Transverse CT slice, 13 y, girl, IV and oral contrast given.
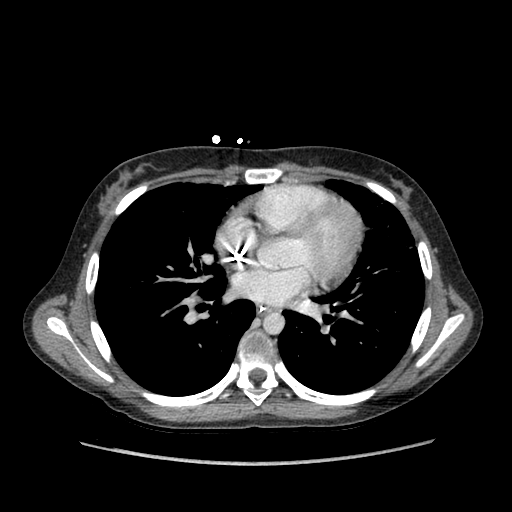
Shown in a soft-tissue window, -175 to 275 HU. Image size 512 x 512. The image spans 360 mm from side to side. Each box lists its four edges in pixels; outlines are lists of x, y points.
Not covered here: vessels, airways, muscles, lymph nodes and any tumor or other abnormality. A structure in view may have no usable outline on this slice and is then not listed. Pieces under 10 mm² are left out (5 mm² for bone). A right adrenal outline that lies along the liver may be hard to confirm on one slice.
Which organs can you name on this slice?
Spinal canal, right lung, left lung, heart, esophagus, right breast and left breast.
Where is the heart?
Outline (292, 182) (317, 184) (345, 198) (361, 218) (361, 246) (346, 274) (328, 289) (288, 300) (255, 297) (237, 288) (227, 275) (216, 251) (216, 232) (227, 213) (250, 194) (275, 184).
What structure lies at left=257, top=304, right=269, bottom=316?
Esophagus.
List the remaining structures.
- Spinal canal: left=249, top=368, right=265, bottom=383
- Right lung: outline (177, 182) (224, 187) (259, 186) (225, 211) (215, 229) (211, 249) (198, 257) (201, 265) (218, 265) (225, 272) (227, 282) (221, 304) (249, 300) (255, 307) (255, 315) (237, 343) (229, 368) (216, 383) (187, 395) (165, 395) (140, 385) (118, 363) (98, 321) (94, 295) (100, 251) (113, 223) (146, 192) with a hole (189, 242) (194, 250) (193, 257) (186, 250) with a hole (202, 273) (211, 277) (201, 284) (159, 279) (188, 278) with a hole (195, 290) (205, 300) (197, 309) (207, 310) (210, 315) (188, 325) (183, 321) (187, 308) (178, 303)
- Left lung: outline (330, 180) (361, 186) (396, 209) (413, 239) (410, 247) (417, 251) (423, 275) (423, 304) (404, 352) (379, 380) (350, 393) (327, 393) (305, 385) (288, 370) (278, 347) (278, 337) (286, 326) (285, 311) (314, 320) (319, 332) (327, 335) (333, 346) (336, 338) (330, 329) (337, 320) (342, 318) (356, 324) (364, 323) (342, 308) (344, 301) (318, 301) (347, 279) (364, 249) (366, 234) (372, 229) (348, 199) (327, 185) with a hole (358, 276) (362, 283) (357, 292) (362, 295) (349, 303) (349, 291); left=325, top=316, right=333, bottom=323
- Right breast: outline (153, 152) (171, 152) (178, 157) (178, 164) (172, 169) (149, 177) (125, 189) (100, 217) (95, 219) (87, 214) (86, 202) (89, 196) (111, 171) (132, 158)
- Left breast: outline (364, 165) (382, 165) (403, 174) (416, 186) (419, 191) (423, 202) (423, 209) (421, 211) (417, 211) (414, 209) (407, 200) (397, 191) (366, 173) (363, 169)
- Skeleton: outline (50, 317) (56, 317) (65, 324) (68, 333) (79, 348) (80, 352) (94, 366) (107, 374) (112, 379) (112, 381) (108, 381) (96, 373) (74, 348) (70, 340) (65, 336) (57, 334) (50, 329) (47, 324) (47, 320); left=85, top=254, right=98, bottom=292; outline (92, 322) (98, 325) (109, 347) (109, 356) (106, 360) (100, 353) (92, 336); outline (141, 186) (145, 186) (145, 190) (122, 211) (116, 213) (115, 209) (121, 199) (132, 190); outline (241, 357) (247, 363) (268, 364) (272, 369) (277, 363) (281, 362) (289, 374) (299, 383) (323, 394) (345, 396) (369, 390) (373, 392) (364, 400) (353, 404) (319, 404) (301, 398) (275, 370) (274, 377) (277, 385) (270, 388) (270, 392) (259, 405) (256, 405) (245, 394) (244, 389) (238, 386) (239, 372) (216, 397) (196, 406) (162, 406) (145, 396) (145, 394) (153, 394) (184, 397) (203, 392) (217, 384) (233, 364) (239, 366) (242, 363) with a hole (255, 367) (260, 367) (267, 372) (267, 377) (262, 384) (266, 390) (259, 395) (248, 390) (253, 386) (247, 378) (248, 372); left=245, top=169, right=281, bottom=183; outline (369, 182) (377, 184) (389, 191) (393, 195) (395, 201) (389, 201) (374, 191) (368, 185); outline (428, 308) (430, 310) (430, 321) (420, 345) (415, 350) (413, 348) (412, 336) (420, 317); outline (459, 314) (462, 314) (463, 318) (458, 325) (440, 343) (431, 355) (421, 365) (418, 366) (416, 364) (417, 362) (428, 352) (436, 342) (446, 321); left=418, top=242, right=432, bottom=277
- Outer skin contour: outline (223, 144) (259, 149) (294, 146) (344, 148) (385, 160) (410, 176) (437, 211) (479, 300) (481, 330) (471, 350) (438, 381) (410, 401) (372, 419) (338, 427) (231, 430) (156, 427) (113, 410) (45, 364) (26, 340) (24, 314) (56, 270) (78, 216) (100, 181) (121, 163) (142, 154) (183, 146) (216, 147)